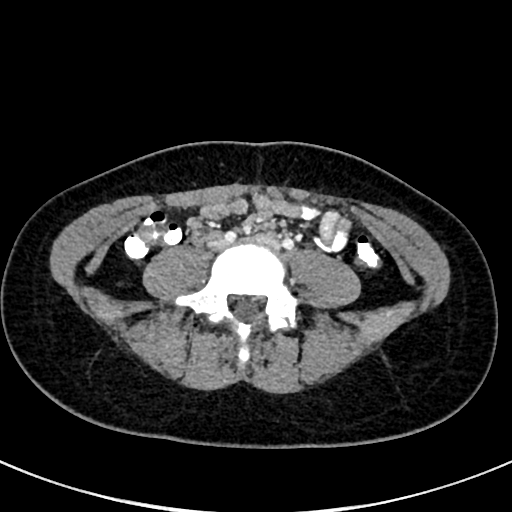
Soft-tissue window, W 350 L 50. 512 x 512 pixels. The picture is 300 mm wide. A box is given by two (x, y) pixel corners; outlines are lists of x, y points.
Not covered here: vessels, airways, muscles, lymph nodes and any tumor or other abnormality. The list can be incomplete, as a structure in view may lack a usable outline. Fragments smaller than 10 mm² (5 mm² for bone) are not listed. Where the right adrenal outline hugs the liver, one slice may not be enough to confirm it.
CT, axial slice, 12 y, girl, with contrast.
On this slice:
| Structure | Location |
|---|---|
| Large intestine | outline (157, 209) (165, 211) (179, 224) (182, 238) (176, 244) (167, 245) (152, 252) (145, 258) (141, 265) (135, 265) (124, 252) (124, 240) (128, 233) (145, 216); (352, 232)-(384, 282) |
| Small intestine | outline (259, 194) (340, 212) (352, 225) (349, 245) (340, 252) (322, 250) (314, 241) (319, 228) (317, 217) (304, 220) (253, 208) (242, 214) (213, 220) (206, 219) (199, 213) (200, 208) (205, 204) (239, 197) (250, 199) |
| Skeleton | outline (247, 244) (265, 248) (281, 264) (281, 282) (296, 301) (293, 325) (286, 316) (284, 319) (287, 325) (274, 330) (271, 328) (269, 315) (265, 311) (265, 295) (229, 293) (226, 303) (232, 317) (224, 315) (216, 321) (211, 320) (211, 315) (207, 312) (196, 312) (191, 306) (176, 302) (178, 297) (199, 292) (207, 285) (212, 267) (222, 253) (229, 248); (237, 323)-(249, 339); (239, 348)-(248, 361) |
| Outer skin contour | outline (209, 140) (286, 140) (341, 150) (403, 180) (445, 207) (464, 224) (478, 243) (491, 273) (498, 331) (487, 375) (461, 409) (433, 427) (377, 443) (295, 449) (213, 447) (130, 435) (94, 425) (57, 405) (28, 378) (1, 334) (0, 322) (1, 269) (27, 220) (56, 194) (101, 172) (156, 150) |